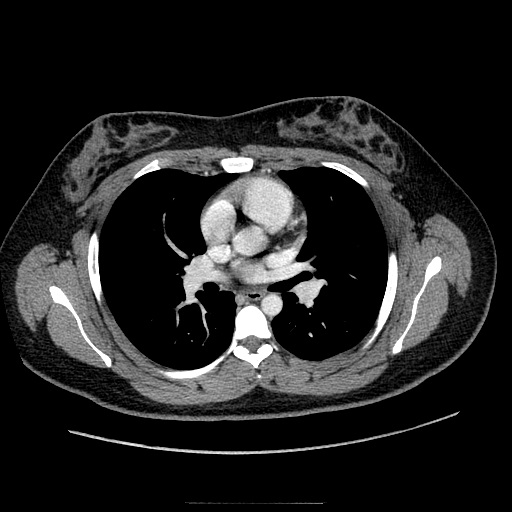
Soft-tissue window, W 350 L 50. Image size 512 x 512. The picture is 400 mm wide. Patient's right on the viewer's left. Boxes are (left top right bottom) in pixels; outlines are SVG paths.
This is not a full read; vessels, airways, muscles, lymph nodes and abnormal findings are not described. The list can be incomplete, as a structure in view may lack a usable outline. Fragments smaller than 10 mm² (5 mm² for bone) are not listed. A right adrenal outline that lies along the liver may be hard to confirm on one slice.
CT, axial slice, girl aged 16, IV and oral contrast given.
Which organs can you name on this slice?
Right breast, right lung, heart, spinal canal, esophagus, left breast and left lung.
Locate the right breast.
Outline M113 112H169L196 116L208 125L209 138L194 147L168 148L133 159L108 173L65 216L58 219L46 216L40 205L39 190L48 167L78 132L100 116Z; about 52.2 cm² on this slice.
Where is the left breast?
Outline M320 96L356 97L392 119L422 147L426 157L422 176L414 183L403 184L366 162L339 151L262 141L252 134V119L263 107Z; about 53.3 cm² on this slice.
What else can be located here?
- Right lung: outline M157 170H180L204 178L233 175L201 206L199 231L205 245L202 253L189 255L181 249L166 231V213L161 214L163 239L186 261L181 266L182 271L173 274L181 279L184 294V298L172 308L175 327L180 324L181 309L194 304L199 309L205 330L201 344L206 342L210 336L206 320L209 312L197 293L203 292L208 282H212L219 292H230L235 303L229 344L208 363L191 369L170 367L142 352L118 324L100 280V237L114 203L141 176Z; about 109.0 cm² on this slice
- Heart: outline M252 173L268 174L289 186L303 204L307 227L299 251L291 261L273 271L243 275L228 271L212 258L202 234L200 217L213 192L235 178Z; about 52.4 cm² on this slice
- Spinal canal: (243 336 261 350)
- Esophagus: (244 290 263 301); about 1.2 cm² on this slice
- Left lung: outline M299 168H330L356 182L373 205L387 250L385 288L371 326L355 344L322 359H306L293 353L276 338L272 328V321L284 307L283 292L272 291L273 284L303 272L309 273L308 279L298 281L287 291L295 295L296 304L312 309L322 288L328 284L326 279L317 276L318 269L312 263L317 253L302 261L298 259L308 237V212L302 198L280 176V172Z with a hole M339 269H345L358 279L351 278L345 272H340Z; about 88.6 cm² on this slice
- Skeleton: outline M51 286L58 287L64 293L80 319L82 329L87 338L96 348L110 359L109 365L106 364L101 356L86 341L72 312L63 304L55 302L53 300L49 290Z; (88 235 99 296); outline M154 160H157L159 162L158 168L135 177V175L140 170Z; outline M219 359L220 360L210 369L197 376L174 377L169 373L198 370L210 365Z; (222 157 252 172); outline M247 306H254L263 314L267 329L270 333L268 337H258L256 335L250 334L235 340V344L237 346L244 347L250 354H256L258 349L264 344H269L271 346V353L262 359L257 367H254L244 359L239 358L232 350H229L235 339L234 335L236 331V318L238 313Z; outline M332 162L341 164L354 171L365 181V183H360L335 167H331L323 163Z; outline M391 256L395 258L397 266V283L395 295L385 321L378 332L374 335L378 327L380 311L388 283L390 263L389 259Z; outline M436 256L441 260V267L427 281L424 286L423 291L418 299L413 321L402 340L401 348L399 351L394 353L392 350L393 347L405 331L410 321L414 299L424 284L426 268L428 264Z
- Outer skin contour: outline M311 96H351L385 113L421 144L480 211L495 247V284L485 320L459 357L418 385L375 403L325 413L240 421H175L127 415L67 391L37 375L26 365L14 338L1 291V239L50 163L80 129L92 120L114 112L152 110L228 116Z